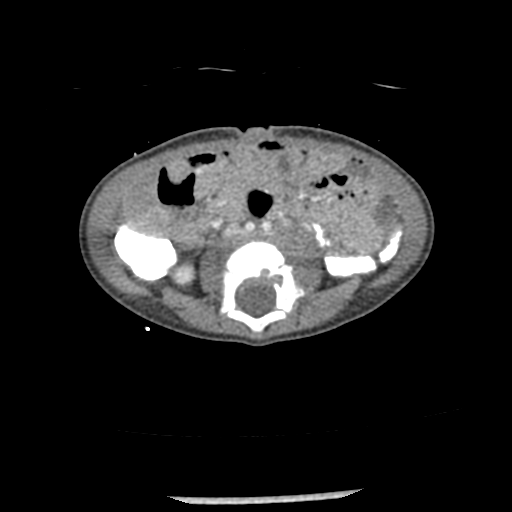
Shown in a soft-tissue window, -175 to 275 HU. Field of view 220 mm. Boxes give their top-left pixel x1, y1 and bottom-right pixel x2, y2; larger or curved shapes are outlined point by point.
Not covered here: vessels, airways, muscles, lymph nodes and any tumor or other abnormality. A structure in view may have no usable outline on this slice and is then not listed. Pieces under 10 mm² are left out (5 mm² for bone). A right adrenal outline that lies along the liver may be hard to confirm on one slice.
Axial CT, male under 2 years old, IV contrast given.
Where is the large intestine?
Outline [125, 222, 137, 225, 171, 241, 178, 255, 178, 260, 163, 277, 152, 281, 139, 279, 131, 273, 115, 253, 113, 237, 118, 227]; outline [252, 186, 263, 187, 275, 196, 275, 201, 271, 210, 263, 219, 260, 220, 251, 218, 246, 213, 244, 208, 244, 193, 249, 187]; outline [315, 220, 323, 226, 329, 238, 336, 246, 357, 254, 372, 254, 376, 252, 398, 221, 401, 222, 403, 227, 403, 237, 397, 254, 379, 269, 364, 275, 330, 277, 310, 228, 311, 222].
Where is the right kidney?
At x1=172 y1=261 x2=195 y2=287.
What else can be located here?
- Small intestine: outline [262, 138, 349, 153, 365, 160, 388, 184, 400, 207, 396, 220, 378, 248, 371, 252, 357, 252, 339, 245, 318, 219, 308, 222, 293, 217, 272, 220, 271, 214, 278, 198, 261, 184, 249, 185, 243, 191, 241, 206, 245, 219, 225, 221, 218, 217, 213, 220, 207, 228, 201, 252, 194, 256, 183, 255, 170, 237, 124, 218, 122, 197, 125, 190, 153, 167, 193, 152, 227, 148]
- Skeleton: outline [252, 241, 266, 242, 275, 246, 284, 259, 283, 263, 291, 267, 295, 286, 303, 291, 303, 294, 294, 300, 291, 309, 285, 313, 285, 317, 269, 322, 259, 331, 253, 330, 242, 321, 229, 317, 226, 312, 221, 310, 224, 298, 224, 274, 228, 270, 227, 262, 237, 249] with a hole [263, 268, 269, 270, 269, 276, 281, 274, 283, 282, 280, 287, 277, 284, 274, 285, 277, 309, 260, 318, 253, 318, 234, 308, 234, 292, 245, 278, 257, 277]
- Outer skin contour: outline [260, 126, 323, 128, 367, 144, 398, 164, 423, 191, 433, 218, 431, 247, 415, 276, 390, 299, 352, 321, 308, 337, 265, 345, 216, 341, 180, 333, 137, 315, 113, 299, 90, 273, 80, 247, 82, 212, 96, 185, 122, 162, 177, 136, 206, 128]